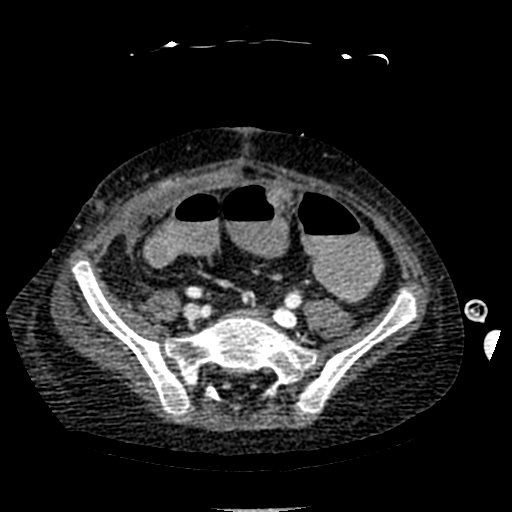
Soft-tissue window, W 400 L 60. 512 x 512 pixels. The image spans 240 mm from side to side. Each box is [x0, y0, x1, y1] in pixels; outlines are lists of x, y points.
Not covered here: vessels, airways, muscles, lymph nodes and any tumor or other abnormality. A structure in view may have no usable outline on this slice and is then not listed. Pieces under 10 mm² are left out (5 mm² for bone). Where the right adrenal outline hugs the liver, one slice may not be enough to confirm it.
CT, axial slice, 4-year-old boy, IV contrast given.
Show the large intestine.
Outline 245,182 317,190 349,208 368,229 384,259 383,272 373,290 356,302 342,301 331,294 310,266 295,215 289,225 289,247 281,257 263,259 244,251 234,244 221,226 218,246 209,256 182,253 160,268 144,260 141,252 144,238 180,198 192,192 222,196.
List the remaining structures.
- Skeleton: outline 80,261 87,263 102,295 115,314 136,334 158,344 165,366 185,392 188,405 184,411 174,414 165,408 152,379 136,354 93,312 73,271 74,266; outline 232,318 249,318 263,323 313,353 315,360 299,378 281,383 273,393 267,391 279,377 267,365 247,369 224,366 209,360 198,365 196,379 189,383 180,365 166,352 164,340 168,337 188,338; [207, 386, 218, 399]; outline 404,290 414,300 414,317 373,343 362,353 333,385 319,411 314,413 304,411 298,404 300,396 321,375 328,361 368,336 384,320
- Outer skin contour: outline 218,126 283,131 330,144 377,178 415,217 452,280 464,321 466,344 461,365 451,386 434,404 388,431 358,441 312,451 235,456 170,451 115,441 73,429 53,411 32,379 14,338 9,317 14,298 44,263 84,203 110,172 165,140 192,130